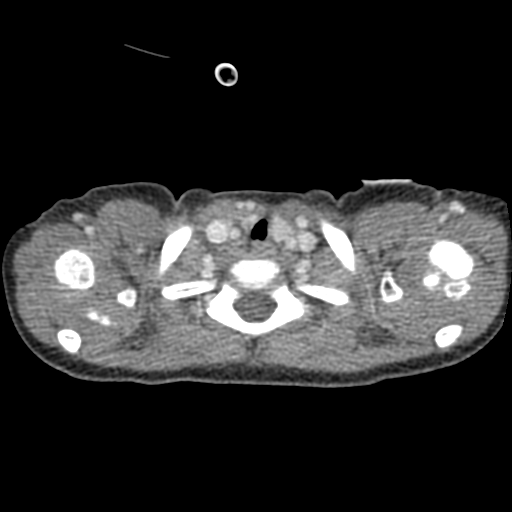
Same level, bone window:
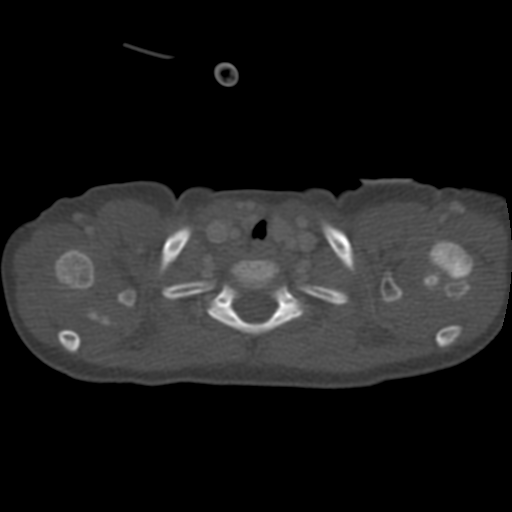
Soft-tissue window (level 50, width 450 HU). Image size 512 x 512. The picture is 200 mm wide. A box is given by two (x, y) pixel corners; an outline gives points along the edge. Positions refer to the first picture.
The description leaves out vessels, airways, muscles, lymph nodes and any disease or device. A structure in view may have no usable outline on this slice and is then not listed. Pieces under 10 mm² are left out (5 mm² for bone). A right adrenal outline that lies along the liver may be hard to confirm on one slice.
CT, axial slice, boy, younger than 2 years, IV and oral contrast given.
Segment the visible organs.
- Vertebral canal: outline (254, 291) (267, 294) (277, 303) (276, 308) (270, 316) (261, 322) (250, 322) (243, 320) (239, 316) (234, 307) (235, 302) (239, 298) (249, 292)
- Esophagus: (250, 243)-(275, 258)
- Bone: outline (71, 249) (78, 250) (84, 253) (90, 259) (93, 265) (93, 283) (84, 289) (69, 287) (66, 283) (62, 283) (55, 273) (56, 261) (61, 255); (57, 329)-(80, 352); (88, 311)-(109, 324); (118, 290)-(135, 306); outline (182, 226) (188, 226) (191, 229) (190, 238) (178, 256) (162, 273) (160, 273) (159, 268) (164, 242) (172, 232); outline (203, 280) (209, 282) (214, 281) (213, 288) (198, 294) (179, 297) (172, 300) (164, 297) (162, 294) (162, 290) (165, 286) (170, 286) (173, 284) (183, 282); outline (224, 284) (236, 290) (238, 296) (233, 300) (231, 305) (237, 314) (246, 322) (261, 323) (268, 319) (278, 305) (271, 293) (283, 285) (287, 287) (294, 297) (306, 306) (304, 308) (305, 311) (298, 318) (269, 331) (259, 334) (242, 332) (212, 318) (206, 311) (209, 301) (207, 296) (212, 299) (220, 292); outline (242, 260) (268, 260) (277, 266) (278, 271) (264, 286) (244, 286) (231, 271) (233, 266); (298, 285)-(348, 305); outline (322, 222) (330, 224) (335, 228) (341, 230) (349, 240) (354, 255) (353, 271) (351, 271) (343, 265) (330, 247) (322, 230); (381, 272)-(402, 302); outline (442, 240) (458, 244) (471, 257) (473, 262) (472, 270) (465, 278) (470, 287) (459, 298) (456, 298) (454, 295) (450, 297) (446, 294) (444, 286) (454, 280) (443, 271) (438, 275) (438, 283) (432, 289) (426, 286) (423, 282) (423, 279) (428, 274) (435, 272) (440, 273) (442, 271) (432, 264) (428, 254) (432, 246) (437, 241); (435, 325)-(461, 347)
- Body surface (skin): outline (388, 178) (474, 190) (489, 194) (510, 208) (511, 272) (506, 303) (510, 307) (484, 346) (447, 367) (340, 388) (91, 381) (68, 375) (39, 358) (18, 333) (1, 300) (1, 246) (18, 229) (52, 205) (94, 188) (144, 181) (176, 189) (341, 191)